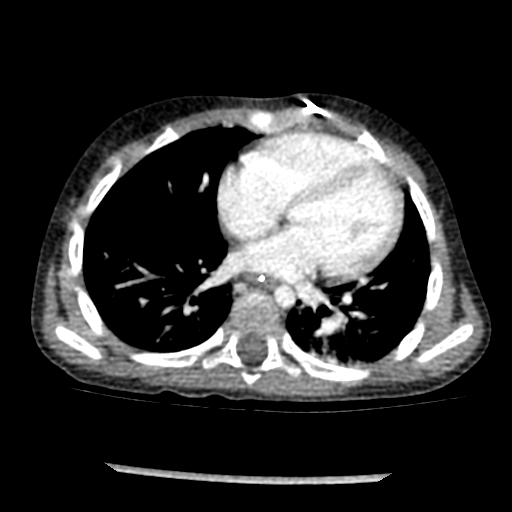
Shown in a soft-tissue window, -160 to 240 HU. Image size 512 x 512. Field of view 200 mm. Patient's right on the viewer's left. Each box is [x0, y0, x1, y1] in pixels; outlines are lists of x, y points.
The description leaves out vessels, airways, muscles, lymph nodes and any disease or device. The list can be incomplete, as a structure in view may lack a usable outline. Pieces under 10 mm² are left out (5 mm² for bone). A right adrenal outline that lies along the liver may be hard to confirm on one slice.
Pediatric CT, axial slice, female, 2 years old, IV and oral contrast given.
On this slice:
Right lung at outline 215,127 237,127 253,135 225,164 217,181 215,217 226,251 221,261 210,270 202,265 200,258 197,263 203,279 180,302 165,305 160,314 164,316 176,310 185,317 195,314 199,306 191,299 223,286 228,289 229,310 216,329 195,345 163,351 131,344 108,326 86,285 86,230 110,189 145,157 191,132 with a hole 204,171 210,175 210,184 198,193 197,187 with a hole 134,261 162,277 116,290 113,287 115,283 140,275 132,265; about 35.5 cm² on this slice. Heart: outline 300,130 331,134 360,146 394,177 403,197 402,226 392,248 371,269 343,282 299,282 278,278 265,270 242,270 232,257 224,236 218,196 227,166 258,140; about 34.9 cm² on this slice. Spinal canal at outline 253,331 261,335 267,341 271,349 269,355 260,362 247,362 240,359 236,355 233,348 233,344 236,340. The esophagus is at [251, 273, 270, 287]. Left lung at outline 323,306 328,310 328,313 318,320 316,326 313,329 310,329 306,326 301,326 300,337 299,339 295,339 288,329 286,323 289,314 292,311 295,311 300,316 306,310 309,310 314,315 316,311; outline 407,199 419,215 427,243 429,273 425,296 411,328 399,341 385,351 369,354 364,347 380,331 364,326 365,322 376,316 361,308 356,295 363,288 373,291 384,290 388,286 387,280 375,283 374,272 396,248 404,230; about 9.8 cm² on this slice. The skeleton is at [56, 325, 100, 359]; [68, 224, 83, 275]; [76, 288, 101, 334]; outline 115,161 117,161 120,165 117,177 94,208 87,212 84,211 88,206 90,196 97,185 102,179 114,171; outline 220,328 223,334 221,342 202,351 189,365 178,367 145,364 138,361 135,357 137,355 142,354 168,354 188,350 207,341; [146, 128, 177, 151]; [203, 335, 240, 367]; [242, 373, 259, 383]; [252, 112, 270, 131]; [263, 338, 283, 369]; outline 286,333 292,342 304,353 310,355 313,354 315,358 324,363 332,363 334,365 345,368 362,370 366,373 365,375 358,379 348,381 331,380 311,375 291,353 284,349 283,337; [288, 366, 299, 374]; [357, 132, 389, 161]; [397, 323, 423, 359]; [408, 178, 435, 239]; outline 467,324 471,325 472,331 463,341 431,357 426,362 419,361 419,358 423,353 439,344 463,325; [426, 263, 442, 309]. Outer skin contour: outline 198,94 343,96 368,104 408,128 425,147 445,183 485,303 489,337 481,356 454,381 429,393 399,399 323,405 126,393 89,385 57,367 36,341 30,311 40,248 66,179 90,143 117,118 152,102.